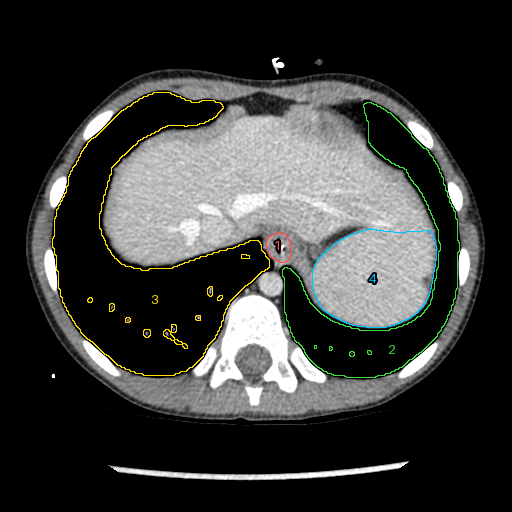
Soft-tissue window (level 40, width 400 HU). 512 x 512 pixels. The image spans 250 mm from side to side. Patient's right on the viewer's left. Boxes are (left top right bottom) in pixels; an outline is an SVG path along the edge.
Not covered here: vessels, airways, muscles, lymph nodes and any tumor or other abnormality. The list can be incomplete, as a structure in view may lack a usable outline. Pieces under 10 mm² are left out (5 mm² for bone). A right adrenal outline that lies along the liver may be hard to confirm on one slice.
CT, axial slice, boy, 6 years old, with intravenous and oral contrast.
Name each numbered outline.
1: esophagus
2: left lung
3: right lung
4: spleen
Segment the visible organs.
- Right lung: outline M153 92H170L192 102L214 100L223 108L204 123L168 125L144 137L111 168L99 214L101 234L111 253L126 266L142 270L171 268L249 240H258L269 259V267L229 302L221 326L203 356L186 371L174 375H143L125 369L80 332L60 296L52 247L56 209L81 151L121 110Z
- Liver: outline M246 116L277 118L341 139L359 140L381 164L411 187L427 222L422 229L405 225L386 227L374 221H350L316 238L272 222L256 227L237 241L185 257L153 261L130 257L113 238L106 217L111 179L117 167L154 134L187 131Z
- Spinal canal: outline M252 345L261 346L266 350L269 356V361L265 371L256 375L244 373L238 366L235 356L240 349Z
- Esophagus: outline M278 232L284 233L287 236L291 246V255L285 262H279L272 258L268 253L266 247V239L272 234Z
- Left lung: outline M366 102L390 112L428 150L439 168L457 219V288L444 325L421 352L390 373L375 377H346L317 367L294 340L284 312L282 269L290 268L299 277L309 301L331 320L360 330H388L410 322L430 303L440 249L438 230L428 206L406 170L385 159L368 142V122L363 107Z
- Spleen: outline M369 228L394 232L429 230L435 239L436 260L425 303L411 317L386 327L352 325L330 315L319 305L312 286V270L317 259L340 239Z
- Skeleton: (44 250 56 289); (50 178 65 206); (84 111 111 138); outline M85 341L91 344L111 363L118 372L117 375H113L106 371L92 359L84 347Z; (195 349 216 375); outline M250 295L268 300L277 310L287 341L286 359L296 380L293 391L283 390L275 380L268 381L264 378V374L272 365V357L267 348L254 342L240 347L234 356V363L241 377L238 379L228 377L215 387L211 385L214 369L222 356V339L228 325L230 308L240 299Z; (246 387 261 405); outline M296 348H299L305 358L324 375L325 377L323 381L317 382L309 380L302 375L291 359L292 353Z; outline M433 344H435L436 347L430 358L412 374L405 377H401L400 373L402 370Z; (408 122 432 147); (448 182 462 209); (459 249 469 283)
- Outer skin contour: outline M168 69L203 70L244 78L354 74L389 87L425 118L470 186L484 240L481 278L465 325L451 349L426 376L393 399L364 410L290 424L217 422L166 415L135 405L99 381L72 357L52 329L28 270L26 233L32 206L53 162L90 113L132 78Z